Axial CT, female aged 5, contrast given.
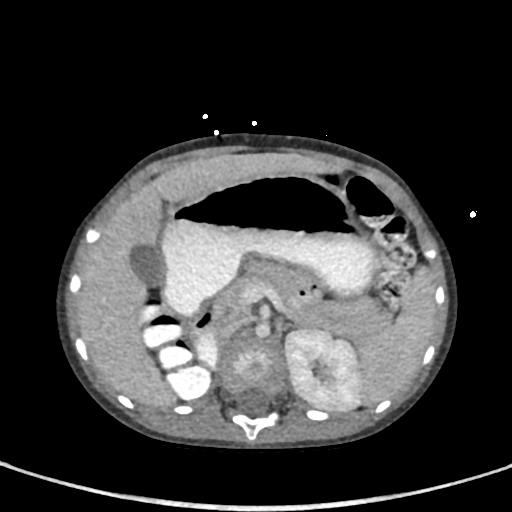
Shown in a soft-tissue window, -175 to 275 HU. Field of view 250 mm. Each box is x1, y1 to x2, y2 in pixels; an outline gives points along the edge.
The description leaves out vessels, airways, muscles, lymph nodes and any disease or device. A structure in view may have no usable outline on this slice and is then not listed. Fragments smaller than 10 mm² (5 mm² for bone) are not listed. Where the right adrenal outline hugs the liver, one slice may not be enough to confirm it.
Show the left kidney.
Outline [303, 328, 323, 330, 334, 339, 345, 340, 352, 346, 362, 394, 361, 401, 354, 408, 341, 412, 320, 410, 311, 406, 294, 390, 286, 357, 285, 338, 290, 332]; area 12.1 cm².
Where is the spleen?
Outline [418, 265, 427, 268, 433, 275, 435, 319, 431, 333, 419, 363, 408, 380, 389, 397, 368, 402, 363, 396, 357, 353, 394, 326]; area 13.1 cm².
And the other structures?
- Liver: outline [241, 154, 306, 156, 331, 163, 343, 171, 258, 175, 225, 183, 192, 197, 161, 201, 162, 214, 155, 243, 133, 243, 128, 256, 128, 267, 145, 290, 145, 297, 136, 313, 141, 341, 177, 397, 174, 407, 152, 407, 117, 390, 88, 350, 80, 321, 80, 296, 86, 264, 105, 226, 145, 185, 189, 162]; area 37.7 cm²
- Gallbladder: x1=130 y1=244 x2=167 y2=287; area 3.1 cm²
- Large bowel: outline [149, 296, 159, 296, 174, 314, 185, 319, 184, 331, 194, 349, 195, 360, 209, 371, 211, 377, 208, 389, 198, 397, 183, 399, 167, 380, 167, 373, 162, 367, 158, 352, 144, 343, 138, 312]; outline [316, 174, 339, 175, 344, 182, 353, 174, 364, 175, 377, 184, 395, 204, 397, 211, 407, 218, 410, 229, 405, 241, 416, 251, 417, 261, 407, 270, 410, 279, 396, 312, 389, 310, 373, 289, 381, 261, 371, 228, 355, 214, 338, 192, 318, 179]; area 21.6 cm²
- Stomach: outline [272, 175, 299, 175, 317, 180, 332, 189, 348, 206, 369, 236, 379, 261, 368, 291, 351, 298, 335, 298, 326, 291, 317, 276, 307, 271, 275, 260, 251, 258, 199, 313, 183, 316, 173, 311, 163, 294, 169, 269, 159, 239, 166, 211, 175, 204, 217, 188]; area 48.0 cm²
- Duodenum: x1=188 y1=305 x2=224 y2=369; area 3.6 cm²
- Pancreas: outline [251, 260, 275, 262, 307, 274, 311, 278, 307, 282, 289, 291, 283, 297, 280, 297, 265, 276, 260, 275, 253, 277, 247, 280, 239, 289, 237, 298, 239, 316, 229, 319, 226, 316, 222, 292, 244, 271, 246, 263]; outline [368, 295, 377, 297, 393, 318, 386, 331, 358, 347, 344, 336, 331, 333, 320, 326, 299, 319, 302, 311, 312, 304, 345, 301]; area 11.8 cm²
- Vertebral canal: x1=237 y1=386 x2=269 y2=416
- Small bowel: outline [315, 279, 318, 280, 323, 288, 323, 295, 319, 301, 309, 303, 298, 311, 285, 304, 285, 299, 290, 292]; area 1.8 cm²
- Bone: x1=70 y1=277 x2=79 y2=291; x1=76 y1=340 x2=85 y2=357; x1=87 y1=230 x2=98 y2=241; x1=120 y1=396 x2=131 y2=407; x1=177 y1=406 x2=190 y2=413; outline [272, 414, 275, 415, 273, 423, 271, 425, 263, 427, 252, 438, 249, 437, 245, 430, 234, 420, 236, 416, 245, 416, 250, 419, 256, 419, 265, 418]; x1=308 y1=410 x2=326 y2=419; x1=378 y1=402 x2=387 y2=411; x1=424 y1=348 x2=433 y2=361; x1=436 y1=289 x2=443 y2=302
- Body surface (skin): outline [233, 132, 315, 138, 374, 158, 410, 188, 447, 247, 455, 274, 457, 314, 445, 359, 413, 406, 368, 437, 352, 443, 264, 448, 208, 447, 156, 441, 123, 424, 103, 409, 83, 387, 64, 353, 56, 321, 57, 281, 68, 244, 84, 216, 125, 172, 153, 152, 187, 140]